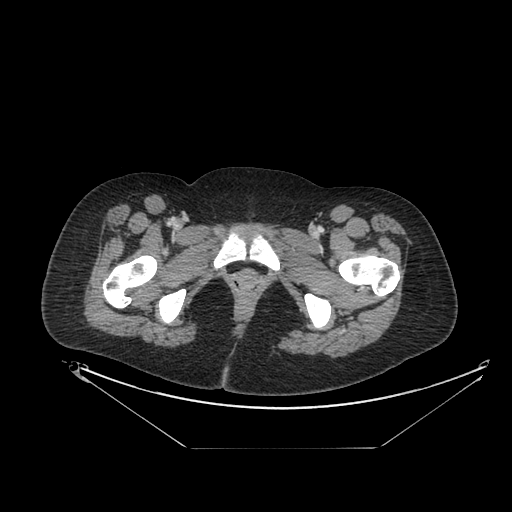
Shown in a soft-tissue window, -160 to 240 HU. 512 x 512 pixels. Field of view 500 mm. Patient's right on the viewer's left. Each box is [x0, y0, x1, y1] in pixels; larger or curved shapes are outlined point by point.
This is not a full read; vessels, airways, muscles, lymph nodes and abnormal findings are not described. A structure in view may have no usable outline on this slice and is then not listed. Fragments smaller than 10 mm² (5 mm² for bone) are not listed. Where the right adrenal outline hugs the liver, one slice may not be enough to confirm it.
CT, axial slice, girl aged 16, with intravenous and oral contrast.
On this slice:
[{"structure": "right proximal femur", "location": ["outline 146,255 150,255 155,259 155,273 149,279 139,285 126,287 123,291 123,295 130,297 131,301 124,307 114,307 108,302 104,294 102,287 104,281 117,266 126,264"], "area": "15.2 cm²"},
{"structure": "rectum", "location": ["outline 239,295 248,295 254,299 253,310 251,316 247,321 237,321 234,318 235,299"], "area": "4.5 cm²"},
{"structure": "left proximal femur", "location": ["outline 370,256 383,258 393,262 397,266 399,280 395,288 384,295 377,295 370,284 354,284 347,281 340,274 338,267 342,262 349,259 365,258"], "area": "16.0 cm²"},
{"structure": "other bones", "location": ["outline 181,289 185,290 185,296 183,299 182,306 178,314 170,322 165,322 161,318 159,313 159,301 164,296 174,293", "outline 233,233 239,239 242,240 245,245 245,258 230,261 217,268 214,266 214,260 222,249 224,243", "outline 258,236 260,236 266,241 277,257 280,266 279,269 272,269 264,263 256,259 250,258 250,250 254,243 254,239", "outline 308,293 321,299 324,299 329,303 330,316 328,321 321,327 316,327 313,324 307,311 304,296"]},
{"structure": "skin surface", "location": ["outline 231,166 290,172 328,188 380,188 409,201 433,229 453,279 457,316 447,338 432,349 375,377 342,389 305,397 245,397 221,389 192,389 176,385 117,361 75,351 50,336 40,305 44,277 66,220 86,194 107,180 135,172 156,172 192,182 208,172"]}]